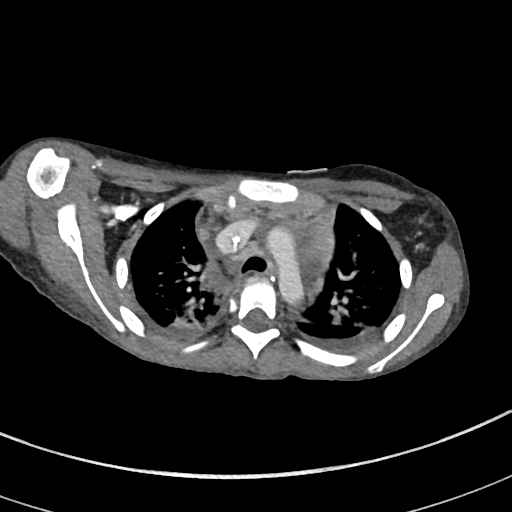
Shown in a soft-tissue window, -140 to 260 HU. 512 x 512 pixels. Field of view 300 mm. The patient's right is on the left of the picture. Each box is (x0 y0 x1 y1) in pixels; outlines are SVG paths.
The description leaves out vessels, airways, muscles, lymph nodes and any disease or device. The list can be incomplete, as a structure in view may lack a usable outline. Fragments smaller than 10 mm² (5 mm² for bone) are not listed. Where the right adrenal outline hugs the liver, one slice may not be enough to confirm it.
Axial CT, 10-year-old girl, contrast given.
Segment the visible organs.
| Organ or tissue | Where |
|---|---|
| Right lung | outline M184 202L195 205L192 213L193 233L203 251V258L191 263L181 254L174 262L186 268L173 281L175 284L185 283V295L175 299L172 305L163 306L172 317L162 324L138 300L132 275V255L152 223Z |
| Spinal canal | outline M256 308L260 309L268 320L267 326L262 331L258 332L252 331L246 323L247 315Z |
| Esophagus | (253 270 277 284) |
| Left lung | outline M341 205L357 213L383 238L397 264L399 289L387 316L379 324L354 317L361 309L370 306L367 303L353 305L350 302L363 299L353 287H345L340 292L332 289L324 310L329 323L343 326L344 320H350V325L357 332L346 337H326L303 329V325L315 323L307 311L324 291L331 268L340 282H350L362 270L359 267L362 260L358 258V251L352 247L351 241L346 249L351 258V270L345 273L337 260L336 213Z |
| Bones | outline M46 148L52 149L56 156L60 158H66L69 161V166L62 188L57 193L43 198L30 187L27 180V173L35 156L41 150Z; outline M67 205H73L74 207V218L82 242V253L84 262L83 264L87 271L89 281L107 311L122 324V331H120L114 325L97 302L86 282L78 257L59 234L58 211Z; outline M120 258L125 260L127 266V279L123 287L121 288L118 285L116 279V264Z; outline M121 306L127 308L138 318L143 326V335H138L127 326L120 312Z; (144 204 163 223); (185 342 205 351); (230 198 234 206); (230 300 235 310); outline M236 325H239L252 333H261L271 329H276L279 332V334L270 339L259 350L256 357H254L252 351L247 344L232 331V328Z; outline M259 282H265L273 289L275 296L274 316L270 318L260 307L255 306L250 309L243 317L240 318L238 314L240 311V300L244 289L249 285Z; outline M244 180H256L261 182L288 184L296 189L297 195L293 200L282 202H276L267 199H251L243 194L239 189L240 184Z; outline M298 341L305 342L321 350L333 354L350 356L355 359L351 363L342 366L327 364L303 353L298 344Z; (360 208 381 229); outline M436 293L441 294L444 297V302L439 307L429 313L419 329L407 344L387 360L380 370L377 371L376 368H374L371 371L369 370L371 366L396 350L411 335L425 313L429 298Z; outline M401 314H403L404 316V321L400 330L391 340L386 341L384 336L386 328L397 316Z; (400 260 411 287) |
| Skin surface | outline M51 136L203 168L278 172L297 177L330 174L341 165L366 164L394 172L433 193L451 213L461 238L469 278L465 312L454 330L435 348L400 369L369 379H257L169 367L141 359L64 312L1 259V160L32 140Z |